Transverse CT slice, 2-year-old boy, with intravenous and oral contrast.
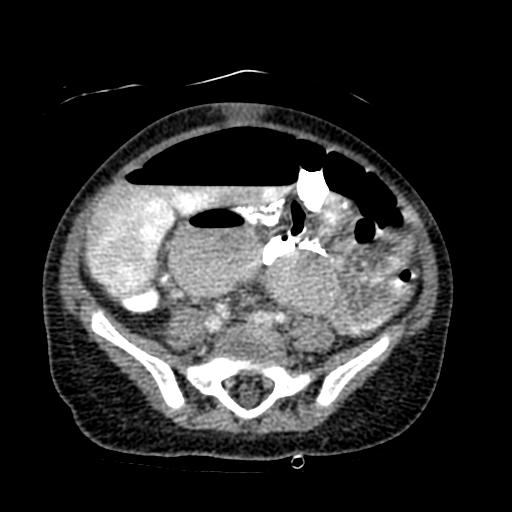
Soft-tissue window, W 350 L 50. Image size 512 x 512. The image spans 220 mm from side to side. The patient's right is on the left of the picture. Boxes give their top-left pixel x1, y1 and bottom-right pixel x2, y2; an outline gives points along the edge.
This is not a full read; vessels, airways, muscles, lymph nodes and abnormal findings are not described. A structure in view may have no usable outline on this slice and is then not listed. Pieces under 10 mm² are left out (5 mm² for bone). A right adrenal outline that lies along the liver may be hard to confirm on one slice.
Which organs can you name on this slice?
Large intestine and small intestine.
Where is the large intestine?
Outline [242, 125, 263, 125, 291, 134, 295, 139, 293, 151, 298, 165, 295, 187, 278, 200, 232, 207, 254, 229, 261, 242, 263, 256, 258, 269, 239, 287, 213, 297, 171, 301, 148, 315, 128, 311, 97, 286, 82, 261, 84, 231, 97, 202, 125, 174, 161, 148, 209, 130]; outline [296, 249, 307, 249, 320, 254, 335, 271, 339, 285, 338, 297, 334, 306, 323, 315, 309, 316, 286, 311, 279, 307, 266, 292, 265, 277, 270, 264, 278, 257].
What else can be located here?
Small intestine: outline [298, 139, 312, 140, 342, 152, 373, 170, 396, 194, 411, 230, 419, 262, 415, 293, 398, 316, 370, 334, 346, 336, 331, 324, 329, 316, 338, 304, 341, 282, 334, 263, 327, 256, 310, 247, 294, 247, 265, 263, 265, 248, 259, 232, 235, 209, 273, 204, 297, 187, 300, 164, 295, 146]
Bones: outline [98, 312, 100, 312, 113, 328, 128, 342, 168, 365, 183, 398, 183, 403, 179, 407, 173, 408, 168, 405, 151, 372, 138, 359, 122, 347, 93, 330, 92, 317]; outline [216, 358, 226, 358, 234, 362, 238, 360, 245, 361, 250, 366, 256, 366, 240, 368, 220, 382, 228, 396, 247, 411, 260, 405, 274, 390, 275, 382, 263, 372, 264, 369, 276, 366, 282, 368, 292, 378, 307, 375, 309, 380, 294, 393, 278, 397, 261, 413, 253, 417, 243, 417, 223, 404, 216, 396, 203, 393, 188, 378, 187, 370, 190, 367, 207, 364]; outline [385, 336, 388, 339, 388, 343, 385, 349, 359, 369, 344, 384, 332, 401, 327, 405, 322, 405, 319, 403, 317, 399, 322, 390, 326, 377, 338, 367, 359, 356]
Skin surface: outline [217, 102, 291, 108, 342, 128, 391, 165, 422, 199, 437, 223, 449, 255, 453, 282, 445, 352, 437, 383, 426, 406, 408, 428, 389, 441, 353, 453, 270, 462, 135, 456, 111, 451, 88, 438, 60, 397, 50, 372, 42, 309, 44, 263, 60, 218, 94, 171, 139, 131, 177, 110]